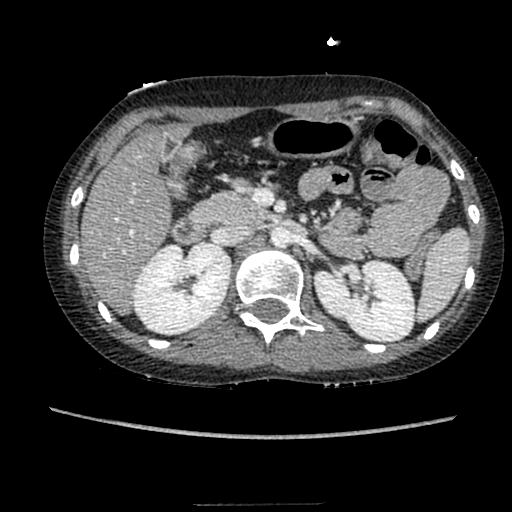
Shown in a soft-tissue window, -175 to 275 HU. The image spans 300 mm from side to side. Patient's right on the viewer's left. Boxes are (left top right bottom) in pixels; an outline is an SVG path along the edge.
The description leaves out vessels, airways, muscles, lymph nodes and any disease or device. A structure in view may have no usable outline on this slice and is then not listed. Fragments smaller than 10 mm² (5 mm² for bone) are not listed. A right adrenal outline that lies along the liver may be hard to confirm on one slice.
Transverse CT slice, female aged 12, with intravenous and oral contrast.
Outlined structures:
Liver: outline M180 122L190 127L189 133L179 138L163 130L158 144L159 175L171 206L169 228L133 280L129 311L120 314L99 296L86 270L80 241L84 205L100 172L127 143L153 126Z
Right kidney: outline M202 242L217 246L230 259L227 288L221 303L202 323L183 333L168 335L149 329L133 305L134 288L142 269L153 254L170 244L178 245L185 255Z
Gallbladder: (161 132 181 160)
Large intestine: outline M191 139L201 142L204 149V155L195 162L187 171L184 177L186 195L183 199H177L173 197L168 190V169L178 150Z; outline M383 117L397 120L422 142L430 152L429 161L425 164L411 163L396 169L382 163H365L360 153L362 140L370 127Z; outline M432 229H438L439 235L427 249L423 258V262L418 277L414 280L411 279L404 271L406 261L413 253L422 236L427 231Z
Duodenum: (172 217 206 244)
Pancreas: (190 178 269 225)
Spinal canal: (252 298 286 322)
Stomach: outline M298 117L344 118L355 124L359 133L349 149L336 155L311 158L275 155L268 147L269 132L281 121Z
Small intestine: (298 165 354 200); outline M373 166L385 168L394 175L407 166L437 168L450 180L447 200L435 223L420 234L409 253L381 257L367 250L362 260L335 255L319 242L318 235L323 226L337 212L348 207L360 215L362 221L356 231L362 232L371 226L374 209L383 203L369 199L361 188L362 172Z
Left kidney: outline M368 260L382 261L397 268L411 291L413 324L408 333L397 341L382 342L362 337L344 318L332 315L316 293L314 276L318 271L357 273Z
Spleen: outline M454 227L465 229L469 237L470 251L465 270L448 302L427 320L419 321L416 316L424 279L426 256L433 244Z
Bones: (70 246 78 263); (72 189 82 205); (98 303 110 321); (150 340 168 348); outline M261 251L288 256L296 262L302 273L300 312L313 323L320 325L321 330L308 329L301 333L288 327L278 330L267 341L256 327L244 322L242 315L245 313L251 314L266 324H274L289 312L288 306L278 298L264 297L247 303L238 293L236 276L241 264L251 254Z; (366 344 384 352); (424 323 438 338); (451 162 463 178); (465 268 473 287); (468 206 479 222)
Skin surface: outline M218 74L248 77L361 74L382 78L414 94L475 157L485 171L499 205L505 242L503 267L487 312L467 339L448 357L409 377L366 385H315L271 378L220 387H192L133 373L105 357L72 326L52 292L42 248L44 218L58 175L90 131L126 95L179 78Z